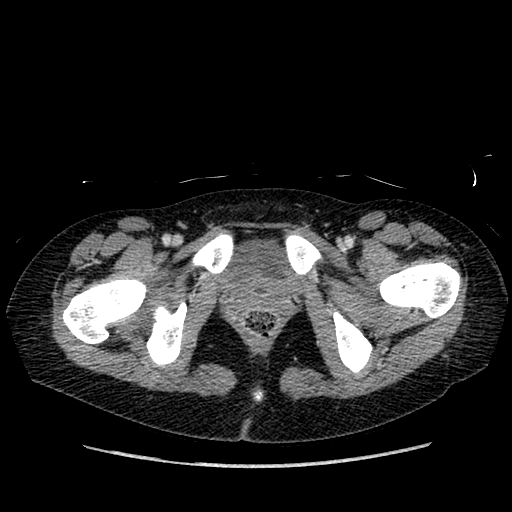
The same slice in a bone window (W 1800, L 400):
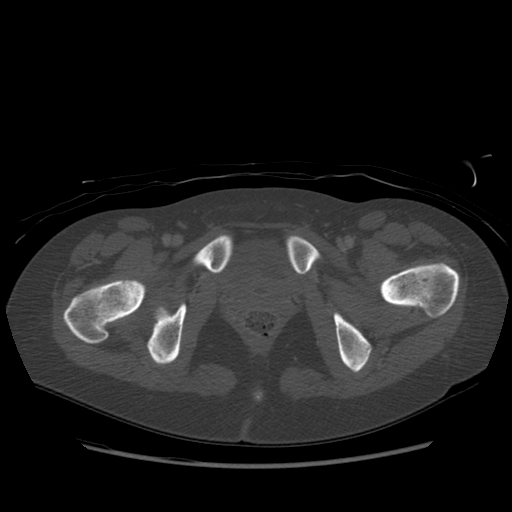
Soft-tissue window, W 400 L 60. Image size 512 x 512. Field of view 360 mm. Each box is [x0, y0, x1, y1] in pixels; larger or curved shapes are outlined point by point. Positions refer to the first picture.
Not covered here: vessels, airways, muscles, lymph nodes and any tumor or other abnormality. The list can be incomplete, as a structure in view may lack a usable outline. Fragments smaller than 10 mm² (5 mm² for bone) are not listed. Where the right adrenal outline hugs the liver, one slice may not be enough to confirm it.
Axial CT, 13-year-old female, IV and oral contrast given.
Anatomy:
[{"structure": "urinary bladder", "location": ["outline 251,240 274,241 283,249 295,278 295,288 291,293 284,295 234,295 224,290 222,281 232,263 237,247 243,242"]},
{"structure": "rectum", "location": ["outline 253,306 269,308 276,312 280,318 280,324 277,330 273,336 262,346 259,346 254,343 245,331 241,322 242,312 247,308"]},
{"structure": "right proximal femur", "location": ["outline 120,280 135,280 144,286 140,305 132,312 105,323 102,326 108,333 105,339 97,343 82,341 65,323 64,310 74,296 90,288"]},
{"structure": "left proximal femur", "location": ["outline 435,262 441,262 451,267 458,275 455,299 444,313 432,317 422,307 394,304 383,298 380,287 385,279 410,268"]},
{"structure": "other bones", "location": ["outline 181,303 186,306 186,315 182,329 180,351 172,362 159,365 150,357 146,346 152,333 153,325 156,321 155,311 159,306 162,306 171,315 177,310", "outline 220,234 225,234 230,237 232,244 231,254 224,268 218,273 212,273 205,266 196,264 194,262 194,257 202,247", "outline 291,235 298,235 307,240 319,252 319,257 315,260 309,270 304,274 297,273 292,267 289,260 286,242", "outline 335,312 337,312 347,322 358,329 371,346 368,360 358,372 354,372 346,366 339,355 335,335 335,325 333,320 333,314"]},
{"structure": "skin surface", "location": ["outline 231,188 295,188 348,202 401,198 426,204 462,222 485,244 507,289 507,304 499,332 485,365 437,400 401,419 351,435 286,447 261,446 275,443 207,441 175,435 123,419 34,380 10,326 8,301 22,272 47,242 70,225 95,214 156,208"]}]